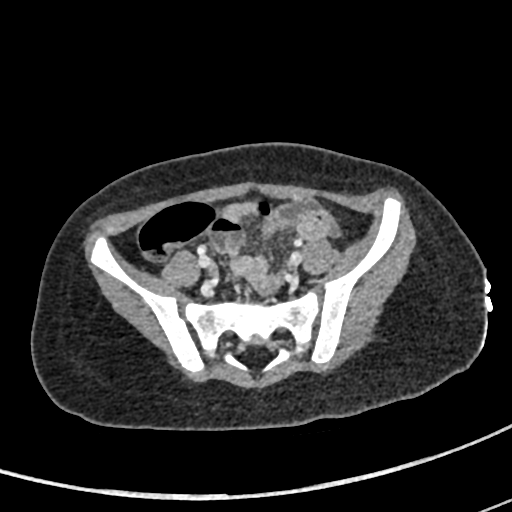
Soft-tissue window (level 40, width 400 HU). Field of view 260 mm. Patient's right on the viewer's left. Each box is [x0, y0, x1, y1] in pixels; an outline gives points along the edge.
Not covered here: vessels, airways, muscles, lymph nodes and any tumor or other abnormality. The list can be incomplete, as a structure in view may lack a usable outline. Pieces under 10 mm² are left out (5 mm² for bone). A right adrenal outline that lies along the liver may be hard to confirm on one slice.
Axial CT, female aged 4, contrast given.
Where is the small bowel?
Outline 252,199 263,200 272,208 301,199 315,200 334,216 340,232 331,237 307,240 302,239 294,227 285,227 264,241 262,218 255,214 242,215 240,220 246,238 237,254 261,254 267,260 267,270 271,274 280,268 287,272 280,287 267,296 260,295 246,279 234,274 230,256 219,253 207,234 218,217 219,206; area 14.6 cm².
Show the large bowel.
Outline 186,201 199,201 213,206 217,210 217,215 211,225 203,234 172,251 164,263 146,259 138,246 137,230 139,226 163,208; area 8.2 cm².
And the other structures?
- Bone: outline 99,238 105,240 112,257 131,280 154,294 175,299 177,314 185,323 203,364 201,369 192,371 182,365 154,311 138,292 92,262 92,251; outline 310,292 316,296 317,312 310,326 310,337 303,343 296,340 289,328 278,325 266,338 253,333 247,340 234,330 225,329 217,337 215,347 208,350 202,345 197,330 186,316 186,306 191,303 206,306 235,303 270,307 299,299; [225, 354, 245, 369]; [265, 350, 289, 369]; outline 388,198 394,199 400,204 394,238 380,258 352,286 333,354 327,361 316,362 312,356 321,325 321,314 328,284 350,272 366,256 378,234 384,203
- Body surface (skin): outline 257,142 309,144 376,161 407,173 426,187 464,231 487,274 489,317 485,340 475,360 461,373 412,399 352,417 296,427 253,431 119,429 89,423 60,408 48,396 36,375 31,355 31,330 44,263 63,224 89,197 134,170 180,156